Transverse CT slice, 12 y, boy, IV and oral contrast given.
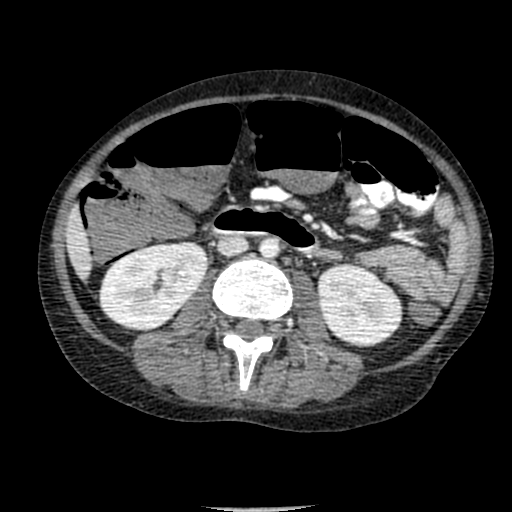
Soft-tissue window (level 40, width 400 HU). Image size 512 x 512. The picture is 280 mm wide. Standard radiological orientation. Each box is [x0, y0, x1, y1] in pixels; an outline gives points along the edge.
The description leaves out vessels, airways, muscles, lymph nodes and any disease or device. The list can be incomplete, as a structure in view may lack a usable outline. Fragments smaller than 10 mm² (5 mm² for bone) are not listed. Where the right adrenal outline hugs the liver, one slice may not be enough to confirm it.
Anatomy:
Liver at [66, 208, 91, 279]. The duodenum is at outline 234,206 252,206 259,209 271,208 286,212 308,227 315,236 317,245 313,249 301,251 270,233 224,232 216,229 212,225 214,216 218,212. Small intestine at outline 266,185 278,185 288,191 293,196 307,202 308,205 303,208 297,208 284,205 262,203 254,201 249,197 248,195 251,190; outline 351,114 379,122 415,142 455,192 466,223 467,253 461,281 449,303 438,305 416,299 390,275 352,261 351,254 357,250 405,244 418,248 422,236 415,221 394,216 377,229 359,229 346,222 350,204 344,193 346,176 341,166 340,148 344,123. Large intestine: outline 260,98 307,100 344,113 338,137 335,182 320,192 299,192 266,177 251,161 235,160 229,165 226,182 206,208 193,235 142,245 101,266 94,254 84,219 82,195 90,176 106,155 142,127 170,114 219,102; [408, 300, 438, 325]. Right kidney at outline 180,242 193,242 200,246 205,253 206,267 193,292 170,318 152,328 132,329 116,322 103,311 99,302 100,287 108,268 116,260 151,246. Left kidney at outline 341,264 364,268 391,287 396,294 401,305 401,318 394,330 381,341 366,346 356,345 339,338 328,327 319,302 318,283 325,271. The bones are at outline 249,259 258,259 274,266 281,271 290,285 291,305 276,318 252,318 227,314 218,307 212,296 214,284 221,273 233,263; outline 232,334 237,335 246,343 250,343 256,338 262,336 269,337 272,340 271,348 267,351 262,351 257,357 253,366 247,389 245,390 240,388 239,362 236,352 234,349 224,345 223,342 223,339 227,335. The skin surface is at outline 265,69 304,70 338,76 371,88 402,105 450,149 473,183 487,214 493,241 493,277 484,313 426,394 412,407 390,419 343,431 299,432 238,421 177,421 150,415 108,397 86,382 62,353 46,318 38,287 40,233 50,200 75,162 125,116 167,92 213,76.